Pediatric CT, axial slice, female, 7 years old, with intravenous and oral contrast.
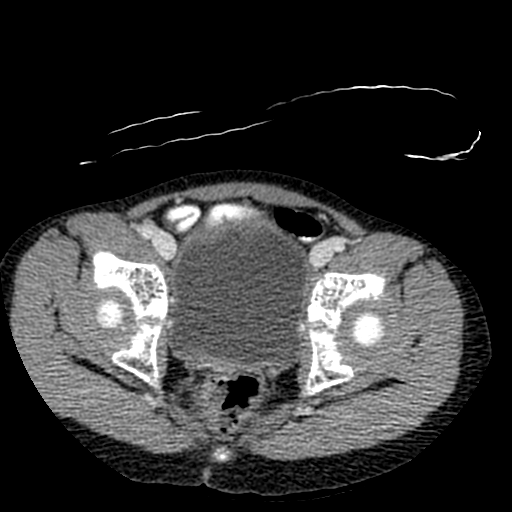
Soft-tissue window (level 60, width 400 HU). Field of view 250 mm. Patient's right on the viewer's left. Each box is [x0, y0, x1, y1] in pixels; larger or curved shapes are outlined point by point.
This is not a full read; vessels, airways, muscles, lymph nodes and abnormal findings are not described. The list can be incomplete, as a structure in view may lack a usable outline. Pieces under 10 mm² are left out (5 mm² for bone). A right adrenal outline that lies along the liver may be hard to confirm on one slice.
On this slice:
Right proximal femur at [96, 300, 120, 327]. Small intestine: outline 242,200 247,201 254,208 255,213 252,216 245,218 225,218 204,223 185,236 180,236 173,232 164,221 163,210 167,206 190,203 225,203. Urinary bladder: outline 237,221 269,224 292,238 303,252 306,285 301,328 295,352 285,361 240,364 194,357 176,350 170,341 169,271 172,262 185,242 199,229. The rectum is at outline 224,366 258,373 263,379 265,388 264,402 258,414 242,427 231,432 218,429 207,419 200,406 198,391 204,373. The large intestine is at [275, 206, 324, 238]. The left proximal femur is at [356, 314, 382, 342]. Other bones at outline 100,252 108,252 118,259 129,262 154,264 158,268 166,286 167,311 163,318 151,314 139,318 130,297 121,288 115,285 98,286 94,280 94,257; outline 150,323 160,327 155,346 155,365 157,367 157,374 159,378 159,384 156,387 152,386 135,373 122,367 112,358 114,353 122,349 129,349 132,344 133,337 141,330 141,327 144,324; outline 317,325 321,326 326,333 332,336 332,340 336,343 335,350 341,356 340,363 349,366 353,371 352,375 347,380 325,387 312,394 308,394 306,386 311,371 313,353 310,332; outline 329,272 355,275 374,274 383,280 382,289 378,295 360,297 342,308 339,313 339,322 335,328 329,327 320,319 310,321 308,318 308,307 311,303 312,291 316,283 322,280. The skin surface is at outline 223,169 278,172 321,186 370,214 417,233 449,258 471,282 489,331 487,362 452,419 425,447 401,465 345,487 283,496 234,494 203,487 146,483 120,472 85,446 64,425 38,390 20,355 1,300 1,253 27,229 65,210 127,196 179,176.